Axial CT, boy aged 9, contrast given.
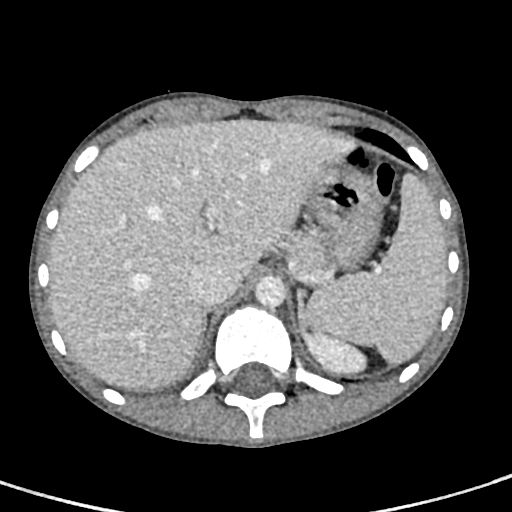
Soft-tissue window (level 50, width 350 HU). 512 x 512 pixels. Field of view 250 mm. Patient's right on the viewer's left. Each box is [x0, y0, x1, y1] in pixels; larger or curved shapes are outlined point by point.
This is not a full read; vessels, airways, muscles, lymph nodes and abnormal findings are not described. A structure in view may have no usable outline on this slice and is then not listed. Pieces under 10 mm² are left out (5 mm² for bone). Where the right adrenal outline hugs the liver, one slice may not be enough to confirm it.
Outlined structures:
The vertebral canal is at [236, 362, 274, 398]. Left lung: outline 366,131 379,132 388,136 406,154 408,158 405,159 399,157 391,151 365,138 364,134. The liver is at outline 220,121 299,124 341,136 352,141 355,147 345,151 339,161 325,162 319,168 294,219 248,276 243,277 218,259 205,259 192,267 186,292 201,307 201,315 191,363 178,379 154,388 128,388 106,381 88,371 76,359 52,312 51,251 62,210 79,180 116,142 145,132. Spleen at outline 409,173 425,186 439,215 445,254 446,297 439,321 424,346 410,358 392,364 375,346 356,344 311,330 306,323 305,310 312,293 338,278 361,271 373,275 382,272 381,262 392,246 400,222 402,180. The stomach is at outline 328,164 346,165 363,174 369,180 379,204 377,239 368,258 360,263 337,263 330,257 320,228 304,203 314,178. Pancreas at [289, 234, 327, 275]. The large bowel is at [343, 145, 370, 170]; [372, 160, 396, 205]. Right adrenal at [199, 308, 211, 340]. Left adrenal: [297, 287, 306, 335]. Left kidney at [305, 332, 365, 373]. Bone at [38, 264, 48, 285]; [46, 210, 58, 228]; [51, 331, 65, 354]; [75, 147, 97, 171]; [103, 389, 124, 404]; outline 209,370 213,371 215,379 205,391 197,397 191,399 184,398 181,394 184,389 196,378; outline 247,307 263,310 282,324 287,333 291,355 285,371 281,372 263,362 252,360 225,374 218,364 216,341 220,326 228,316; outline 272,392 281,393 284,397 284,400 281,403 270,405 265,409 261,422 262,435 261,437 252,437 250,435 250,421 247,414 239,406 230,405 226,403 225,398 228,394 231,393 254,400; outline 299,367 307,373 319,376 339,384 342,387 342,389 338,393 329,394 316,389 305,381 298,381 296,379 296,371; [400, 363, 418, 382]; [408, 147, 427, 169]; [440, 199, 450, 218]; [442, 307, 452, 330]; [448, 252, 458, 272]. Body surface (skin) at outline 168,92 201,92 241,100 290,95 346,100 389,114 425,144 449,183 461,211 469,282 459,331 442,362 415,391 383,413 348,429 302,441 244,448 179,441 140,429 93,404 59,372 40,339 30,305 28,273 38,216 66,161 95,127 131,104.